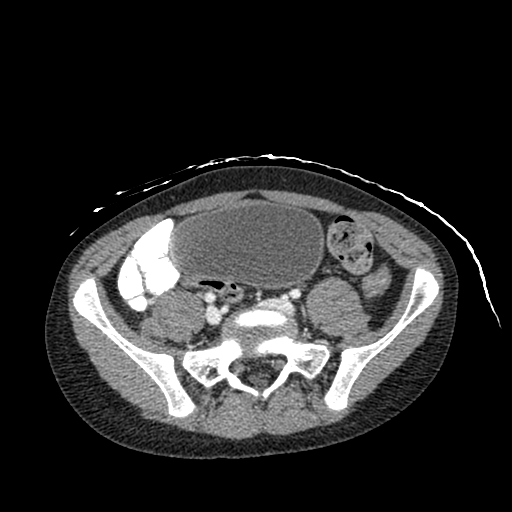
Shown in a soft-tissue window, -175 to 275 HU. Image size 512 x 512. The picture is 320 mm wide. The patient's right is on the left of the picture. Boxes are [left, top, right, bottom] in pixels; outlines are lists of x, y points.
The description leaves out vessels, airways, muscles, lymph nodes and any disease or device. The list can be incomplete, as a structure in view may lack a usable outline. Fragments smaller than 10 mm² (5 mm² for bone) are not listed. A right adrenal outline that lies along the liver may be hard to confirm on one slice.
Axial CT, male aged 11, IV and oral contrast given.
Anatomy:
| Structure | Location |
|---|---|
| Small bowel | outline 170,217 173,221 173,226 168,236 167,256 170,263 179,273 179,277 172,286 157,295 146,287 144,274 132,251 132,246 138,238 151,227; area 8.6 cm² |
| Large bowel | [117, 253, 147, 311]; outline 184,275 199,279 231,280 241,288 243,291 243,296 241,300 237,303 229,303 219,294 208,289 197,288 190,291 187,290 183,288 179,283 180,277; outline 340,214 355,217 371,230 373,262 369,271 371,272 380,266 386,266 390,271 391,282 389,287 378,297 366,297 361,286 365,274 349,273 327,248 326,230 331,220; area 20.3 cm² |
| Bladder | outline 246,200 299,208 315,218 322,232 323,244 312,272 292,283 260,284 230,277 191,275 174,264 170,240 179,224; area 40.5 cm² |
| Bone | outline 89,278 95,282 105,316 123,338 138,348 152,353 163,353 173,358 173,369 179,384 194,405 190,413 182,417 171,415 168,412 168,402 164,393 151,376 75,308 74,295 80,284; outline 226,339 233,339 241,348 241,354 228,365 228,371 242,384 254,389 258,393 257,395 233,387 225,377 206,386 184,367 183,359 186,352 214,348 219,346; [235, 310, 286, 326]; outline 281,336 287,336 295,343 299,342 302,344 318,344 325,346 329,355 321,369 312,377 307,377 299,371 291,371 281,384 264,397 262,394 277,379 288,359 283,353 267,351 260,353 256,348 265,340; outline 418,268 428,271 437,282 438,292 432,302 365,364 351,385 346,406 339,410 330,408 324,398 339,369 342,352 349,347 372,344 392,330 406,310 |
| Body surface (skin) | outline 266,161 309,166 353,182 416,219 441,242 453,261 458,281 455,326 441,367 422,393 394,417 362,435 326,447 240,459 182,459 136,451 111,441 74,410 62,393 48,360 45,320 62,265 87,235 147,194 208,168 |